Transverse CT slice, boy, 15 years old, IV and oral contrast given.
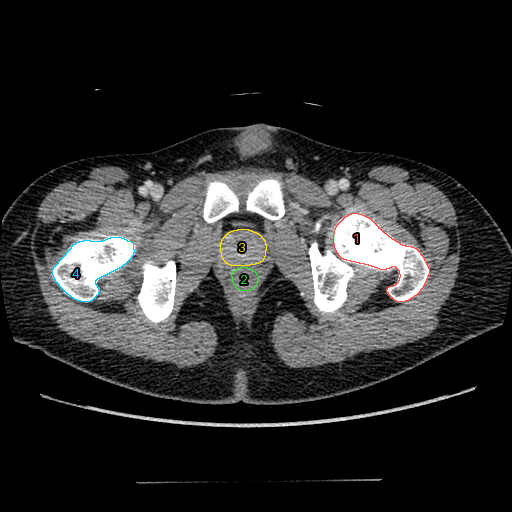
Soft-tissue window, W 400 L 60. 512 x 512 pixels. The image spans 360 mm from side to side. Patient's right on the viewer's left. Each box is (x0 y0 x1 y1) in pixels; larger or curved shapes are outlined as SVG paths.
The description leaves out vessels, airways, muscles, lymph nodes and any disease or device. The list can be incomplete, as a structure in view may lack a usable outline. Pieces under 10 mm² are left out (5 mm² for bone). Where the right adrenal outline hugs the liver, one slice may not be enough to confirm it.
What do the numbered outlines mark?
1: left proximal femur
2: rectum
3: prostate
4: right proximal femur
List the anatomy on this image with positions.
Right proximal femur at outline M110 237H121L133 242V255L121 267L95 281L99 292L92 300L74 299L55 281L52 275L53 267L76 242L83 240L101 241Z. The prostate is at (220 229 266 265). The rectum is at (231 267 258 290). Left proximal femur: outline M351 213L370 218L390 237L420 252L429 268V274L416 295L405 301H396L388 294L387 287L394 285L400 276L394 266L379 269L343 259L338 255L333 244L334 229Z. The other bones are at (138 261 176 322); (203 182 238 222); (246 179 284 220); (309 244 353 312). Outer skin contour at outline M251 124L278 126L346 150L408 158L431 166L459 182L480 202L510 240V295L499 324L380 385L335 399L288 407L243 404L202 407L153 399L76 371L16 339L1 295V219L27 186L46 172L75 160L151 152L208 130Z.